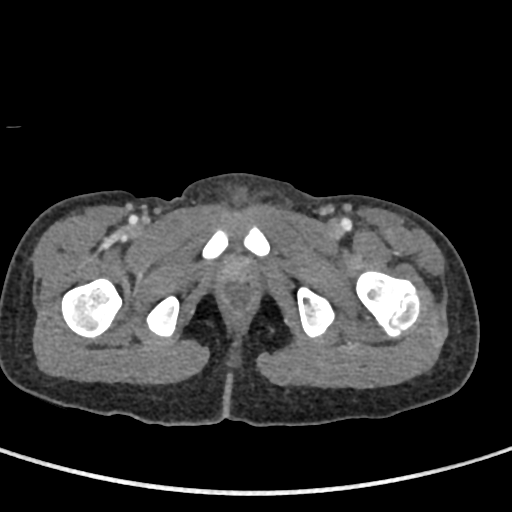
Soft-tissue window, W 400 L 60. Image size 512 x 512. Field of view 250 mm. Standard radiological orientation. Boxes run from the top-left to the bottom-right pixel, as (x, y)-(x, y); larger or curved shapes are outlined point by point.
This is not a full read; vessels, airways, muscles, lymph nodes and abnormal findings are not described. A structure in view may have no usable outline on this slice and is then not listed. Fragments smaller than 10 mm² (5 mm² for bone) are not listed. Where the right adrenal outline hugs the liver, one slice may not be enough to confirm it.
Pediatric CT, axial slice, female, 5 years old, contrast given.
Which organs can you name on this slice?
Rectum, right proximal femur and left proximal femur.
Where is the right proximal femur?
Outline (99, 278) (105, 278) (113, 284) (122, 303) (109, 327) (103, 333) (96, 337) (84, 337) (67, 325) (62, 313) (62, 298) (70, 289).
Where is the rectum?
At (219, 274)-(259, 317).
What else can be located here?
Left proximal femur: outline (368, 271) (382, 272) (396, 278) (406, 279) (414, 286) (419, 298) (419, 314) (414, 324) (402, 334) (397, 336) (388, 335) (359, 298) (356, 292) (356, 283) (358, 277)
Other bones: (147, 296)-(179, 336); (202, 230)-(227, 258); (244, 227)-(269, 255); (297, 287)-(334, 337)
Skin surface: outline (226, 173) (274, 178) (317, 195) (352, 194) (386, 200) (419, 214) (440, 230) (463, 262) (479, 319) (477, 358) (461, 388) (439, 401) (384, 418) (354, 419) (309, 427) (263, 427) (236, 422) (173, 427) (57, 407) (27, 395) (1, 376) (1, 276) (22, 236) (42, 212) (67, 198) (98, 191) (168, 197) (194, 182)